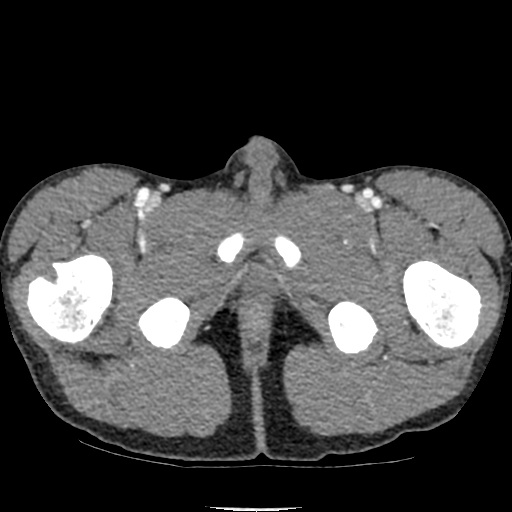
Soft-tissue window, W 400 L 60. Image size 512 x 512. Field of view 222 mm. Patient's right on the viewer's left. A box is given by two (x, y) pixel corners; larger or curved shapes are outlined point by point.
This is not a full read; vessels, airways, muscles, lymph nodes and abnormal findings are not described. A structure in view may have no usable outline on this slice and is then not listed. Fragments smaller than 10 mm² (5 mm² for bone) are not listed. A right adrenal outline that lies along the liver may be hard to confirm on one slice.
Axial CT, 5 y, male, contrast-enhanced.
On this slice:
[{"structure": "upper right femur", "location": ["outline (84, 255) (98, 255) (109, 263) (113, 282) (112, 297) (91, 334) (81, 341) (69, 343) (49, 335) (34, 321) (26, 304) (28, 285) (38, 276) (54, 282) (57, 274) (53, 262) (64, 262)"]},
{"structure": "upper left femur", "location": ["outline (418, 261) (430, 261) (439, 265) (469, 282) (479, 292) (481, 308) (477, 327) (465, 344) (452, 348) (439, 345) (423, 331) (410, 313) (403, 294) (403, 274) (409, 265)"]},
{"structure": "remaining bones", "location": ["(138, 297)-(189, 348)", "(218, 233)-(243, 262)", "(275, 236)-(300, 267)", "(328, 301)-(377, 353)"]},
{"structure": "body surface (skin)", "location": ["outline (255, 138) (272, 141) (305, 172) (324, 178) (386, 166) (421, 166) (454, 174) (478, 188) (510, 224) (511, 272) (507, 299) (510, 304) (481, 375) (462, 405) (446, 421) (353, 455) (300, 462) (270, 459) (193, 462) (151, 457) (107, 444) (69, 424) (46, 401) (22, 357) (1, 304) (4, 300) (0, 272) (1, 224) (18, 202) (45, 178) (89, 164) (119, 164) (175, 178) (199, 176) (220, 166) (238, 148)"]}]